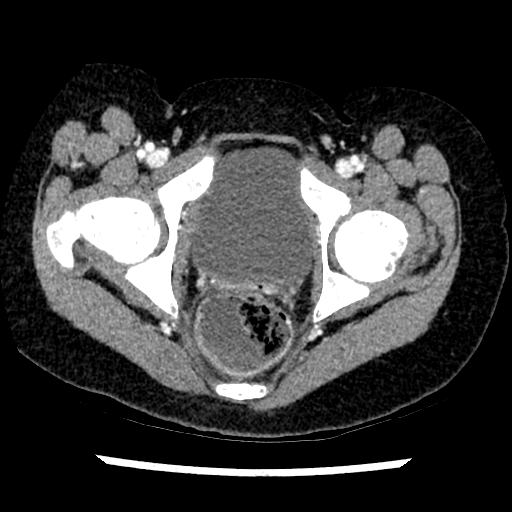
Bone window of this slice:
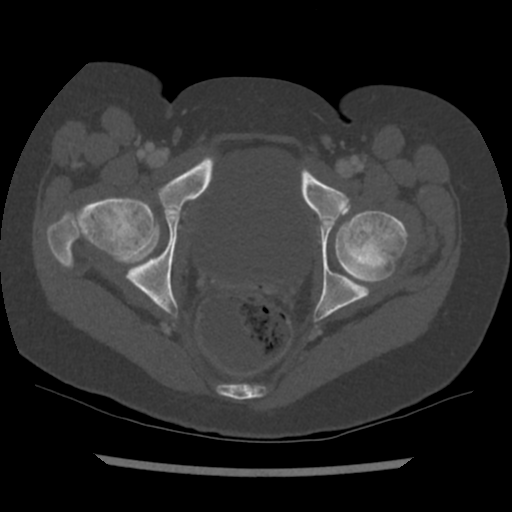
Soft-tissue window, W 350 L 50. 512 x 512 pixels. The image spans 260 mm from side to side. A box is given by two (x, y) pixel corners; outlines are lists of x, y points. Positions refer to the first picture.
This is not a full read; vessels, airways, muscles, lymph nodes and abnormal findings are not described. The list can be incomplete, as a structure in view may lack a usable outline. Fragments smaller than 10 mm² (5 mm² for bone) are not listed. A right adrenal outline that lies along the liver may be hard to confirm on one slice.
Axial CT image, girl aged 10, contrast-enhanced.
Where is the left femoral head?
Outline (365, 209) (383, 210) (399, 218) (408, 234) (407, 244) (394, 274) (374, 283) (365, 283) (349, 277) (338, 264) (334, 254) (334, 239) (339, 226) (353, 214).
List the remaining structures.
Right proximal femur: outline (111, 196) (137, 198) (149, 204) (157, 217) (160, 230) (155, 249) (137, 263) (122, 264) (82, 236) (72, 245) (74, 267) (69, 269) (62, 266) (46, 241) (47, 227) (56, 222) (65, 210) (75, 211) (87, 202)
Urinary bladder: outline (262, 147) (281, 150) (294, 158) (299, 194) (310, 216) (312, 254) (309, 268) (299, 281) (293, 283) (224, 279) (197, 268) (192, 259) (196, 228) (222, 160) (235, 150)
Rectum: outline (228, 291) (259, 294) (278, 305) (289, 319) (292, 328) (289, 349) (278, 363) (263, 373) (248, 377) (226, 375) (211, 365) (200, 350) (195, 333) (198, 307) (207, 297)
Uterus and cervix: outline (217, 280) (240, 283) (269, 283) (276, 285) (277, 291) (273, 294) (269, 294) (249, 289) (220, 289) (216, 286) (215, 282)
Other bones: outline (206, 156) (213, 160) (209, 185) (195, 199) (183, 203) (178, 221) (170, 273) (172, 293) (177, 304) (177, 314) (174, 317) (154, 303) (125, 275) (132, 266) (158, 256) (167, 245) (169, 228) (158, 196) (159, 189); (216, 383)-(265, 399); outline (304, 168) (318, 180) (339, 190) (349, 199) (348, 212) (337, 218) (328, 234) (326, 253) (329, 269) (364, 285) (369, 290) (365, 297) (341, 307) (317, 321) (314, 321) (314, 310) (322, 292) (323, 281) (319, 241) (321, 222) (301, 194) (301, 172)
Skin surface: outline (97, 63) (139, 68) (150, 74) (169, 94) (208, 80) (234, 77) (289, 82) (331, 102) (365, 87) (397, 86) (436, 96) (465, 115) (485, 144) (505, 199) (510, 224) (510, 274) (478, 347) (460, 372) (447, 385) (423, 400) (368, 423) (303, 436) (251, 439) (199, 431) (150, 417) (69, 385) (29, 360) (18, 347) (1, 300) (1, 211) (22, 153) (40, 119) (78, 73)